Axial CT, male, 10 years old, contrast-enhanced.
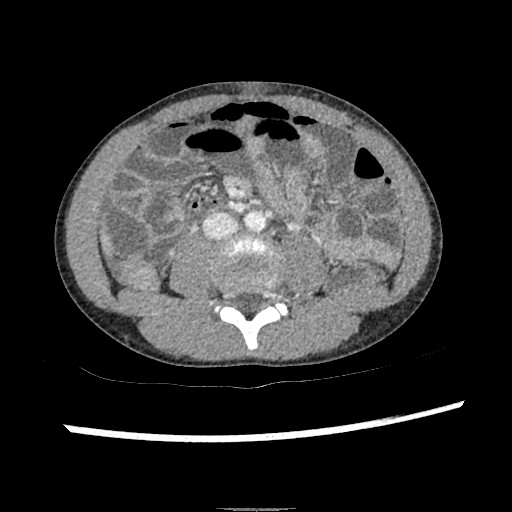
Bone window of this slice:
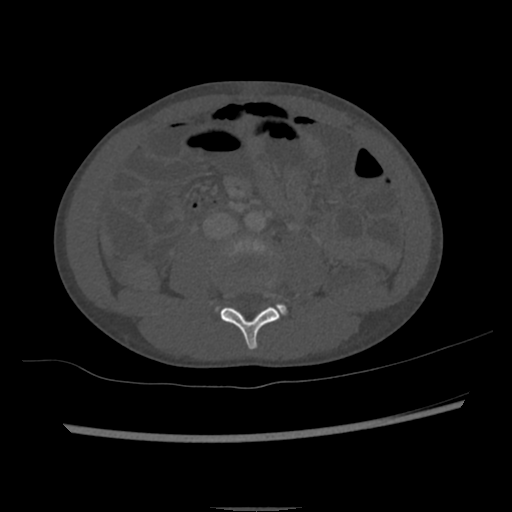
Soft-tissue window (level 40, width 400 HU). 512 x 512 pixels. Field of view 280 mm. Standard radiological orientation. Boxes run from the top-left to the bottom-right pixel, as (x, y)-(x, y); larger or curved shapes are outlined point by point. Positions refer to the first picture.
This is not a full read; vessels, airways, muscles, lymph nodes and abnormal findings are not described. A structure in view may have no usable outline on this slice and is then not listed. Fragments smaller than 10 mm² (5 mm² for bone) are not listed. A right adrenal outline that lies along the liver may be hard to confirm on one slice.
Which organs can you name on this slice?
Spinal canal, liver, small intestine and large intestine.
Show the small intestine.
Outline (235, 100) (275, 102) (331, 123) (354, 136) (380, 161) (395, 188) (404, 224) (403, 253) (391, 274) (366, 255) (346, 261) (328, 255) (324, 252) (321, 238) (297, 222) (282, 220) (258, 198) (250, 180) (237, 174) (222, 174) (211, 164) (205, 175) (185, 185) (181, 202) (188, 206) (206, 196) (220, 195) (226, 202) (226, 208) (205, 213) (194, 221) (181, 236) (173, 259) (166, 267) (159, 267) (143, 253) (128, 252) (116, 261) (113, 273) (110, 273) (104, 259) (112, 256) (114, 248) (110, 235) (99, 225) (99, 214) (117, 170) (162, 124) with a hole (317, 169) (322, 172) (322, 177) (316, 191) (324, 197) (338, 199) (337, 205) (312, 209) (307, 203) (305, 188) (311, 173).
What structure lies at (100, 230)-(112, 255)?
Liver.
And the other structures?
- Spinal canal: outline (243, 293) (259, 293) (260, 301) (255, 310) (250, 312) (243, 312) (238, 308) (236, 304) (236, 298)
- Large intestine: outline (134, 253) (144, 257) (153, 265) (159, 278) (158, 290) (146, 291) (136, 289) (120, 283) (115, 278) (115, 269) (118, 262) (125, 256); outline (359, 258) (368, 258) (375, 262) (385, 273) (383, 282) (378, 284) (361, 284) (334, 291) (331, 290) (329, 288) (329, 284) (332, 270) (339, 265) (346, 264)
- Bones: outline (277, 303) (282, 303) (286, 307) (286, 313) (284, 315) (281, 314) (279, 318) (275, 321) (264, 324) (258, 330) (256, 336) (257, 346) (253, 349) (250, 349) (247, 346) (240, 329) (232, 323) (225, 322) (219, 314) (222, 308) (232, 307) (237, 310) (246, 321) (251, 321) (263, 309) (268, 306) (275, 307); outline (245, 238) (249, 238) (253, 241) (256, 240) (264, 246) (264, 249) (262, 251) (255, 250) (249, 252) (242, 252) (238, 250) (233, 253) (234, 244) (237, 244) (241, 239)
- Skin surface: outline (233, 81) (298, 84) (346, 100) (373, 117) (397, 139) (427, 182) (441, 223) (441, 256) (437, 272) (417, 309) (377, 343) (346, 357) (311, 365) (173, 365) (137, 353) (113, 339) (79, 309) (68, 293) (56, 262) (56, 218) (70, 181) (89, 153) (113, 128) (150, 104) (194, 86)